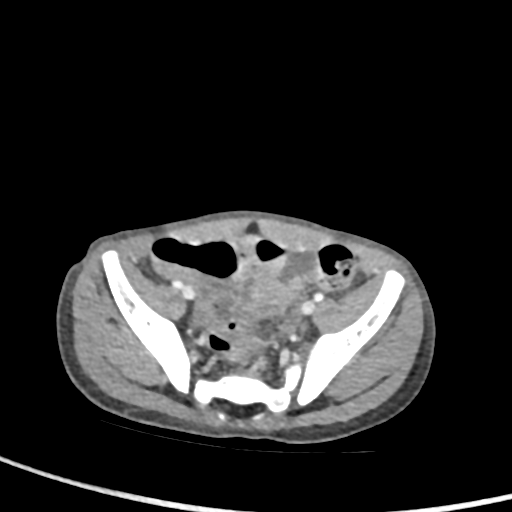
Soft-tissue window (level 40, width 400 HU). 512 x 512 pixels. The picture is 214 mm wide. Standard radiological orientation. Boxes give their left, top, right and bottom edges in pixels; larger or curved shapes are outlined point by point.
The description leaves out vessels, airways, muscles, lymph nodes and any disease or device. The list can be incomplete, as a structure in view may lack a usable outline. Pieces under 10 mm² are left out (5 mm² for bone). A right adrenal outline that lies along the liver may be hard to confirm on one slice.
Pediatric CT, axial slice, 4-year-old female, contrast given.
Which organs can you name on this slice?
Large intestine and small intestine.
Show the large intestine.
Outline (162, 236) (175, 236) (188, 241) (231, 240) (239, 253) (239, 271) (230, 281) (208, 287) (199, 287) (174, 279) (166, 280) (153, 270) (149, 256) (150, 244); left=204, top=330, right=237, bottom=357; left=316, top=242, right=357, bottom=291.
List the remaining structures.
- Small intestine: outline (249, 233) (260, 234) (285, 248) (312, 249) (317, 267) (314, 285) (300, 304) (300, 319) (295, 328) (274, 347) (240, 365) (228, 359) (239, 347) (235, 337) (211, 327) (193, 330) (187, 321) (196, 300) (197, 288) (220, 287) (239, 275) (242, 258) (236, 237)
- Bones: outline (110, 250) (117, 254) (124, 275) (143, 302) (175, 326) (189, 360) (187, 392) (180, 391) (170, 381) (162, 366) (135, 334) (120, 311) (111, 291) (102, 259) (102, 255); outline (295, 365) (298, 365) (300, 368) (297, 383) (288, 393) (290, 397) (287, 406) (277, 412) (271, 410) (266, 403) (261, 401) (237, 403) (223, 397) (213, 396) (206, 403) (202, 403) (194, 394) (196, 384) (199, 380) (217, 382) (227, 376) (256, 379) (270, 389) (278, 390) (285, 385) (286, 371); outline (389, 270) (397, 272) (404, 282) (386, 319) (313, 399) (303, 405) (300, 404) (297, 397) (306, 365) (317, 341) (324, 334) (341, 331) (362, 316) (374, 302)
- Skin surface: outline (234, 210) (293, 216) (337, 232) (373, 240) (397, 252) (413, 267) (431, 303) (435, 339) (425, 380) (402, 410) (378, 425) (340, 440) (288, 445) (206, 438) (150, 427) (112, 415) (80, 392) (64, 367) (56, 333) (60, 291) (75, 263) (93, 243) (109, 234)